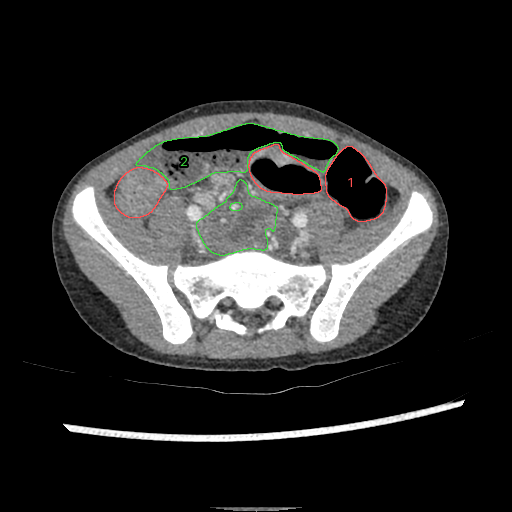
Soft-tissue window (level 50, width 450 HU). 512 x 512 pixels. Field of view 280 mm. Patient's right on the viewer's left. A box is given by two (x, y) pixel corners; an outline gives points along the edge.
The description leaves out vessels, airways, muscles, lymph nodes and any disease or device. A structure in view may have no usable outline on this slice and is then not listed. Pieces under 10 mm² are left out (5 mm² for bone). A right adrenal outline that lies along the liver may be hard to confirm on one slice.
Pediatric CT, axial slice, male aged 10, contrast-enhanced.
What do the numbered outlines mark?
1: large intestine
2: small intestine
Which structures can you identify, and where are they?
[{"structure": "large intestine", "location": ["outline (136, 167) (147, 168) (158, 173) (166, 181) (167, 186) (151, 212) (140, 217) (128, 217) (116, 208) (114, 204) (114, 190) (120, 178) (126, 172)", "outline (273, 144) (278, 144) (284, 153) (315, 171) (320, 179) (321, 190) (314, 193) (292, 194) (270, 192) (260, 188) (250, 175) (249, 160) (254, 152)", "outline (346, 146) (352, 146) (359, 151) (385, 184) (385, 206) (383, 212) (374, 219) (366, 221) (353, 219) (348, 211) (332, 200) (326, 192) (326, 171) (336, 155)"], "area": "23.4 cm²"},
{"structure": "small intestine", "location": ["outline (245, 123) (299, 136) (328, 139) (337, 145) (338, 150) (322, 172) (284, 151) (279, 142) (274, 142) (249, 154) (245, 172) (215, 172) (176, 189) (170, 189) (168, 180) (156, 169) (135, 164) (147, 151) (163, 141) (205, 136)", "outline (239, 179) (246, 183) (248, 192) (252, 196) (277, 207) (275, 227) (273, 231) (269, 228) (265, 230) (266, 249) (248, 248) (219, 255) (205, 246) (196, 228) (196, 222) (224, 202)"], "area": "30.7 cm²"},
{"structure": "bones", "location": ["outline (87, 187) (93, 188) (96, 207) (102, 221) (130, 253) (151, 265) (167, 266) (167, 282) (190, 319) (192, 333) (183, 343) (174, 344) (163, 336) (160, 317) (147, 294) (117, 260) (75, 220) (72, 211) (73, 201) (76, 195)", "outline (242, 252) (260, 252) (291, 265) (320, 265) (326, 278) (311, 297) (305, 313) (290, 315) (277, 329) (259, 331) (270, 324) (284, 307) (275, 295) (268, 296) (254, 308) (243, 308) (227, 295) (207, 316) (198, 317) (187, 296) (174, 283) (176, 268) (201, 266)", "outline (216, 312) (221, 315) (227, 314) (234, 322) (245, 327) (245, 333) (240, 334) (233, 330) (222, 329) (218, 327) (216, 325) (216, 320) (214, 317) (214, 314)", "outline (412, 192) (421, 194) (428, 203) (432, 212) (431, 224) (392, 250) (366, 275) (346, 304) (336, 336) (329, 341) (318, 341) (310, 332) (311, 318) (326, 294) (331, 280) (332, 265) (352, 263) (378, 246) (399, 223) (407, 209)"]},
{"structure": "skin surface", "location": ["outline (230, 100) (285, 101) (322, 112) (403, 156) (433, 183) (447, 215) (445, 267) (426, 314) (400, 341) (367, 357) (299, 370) (183, 369) (145, 361) (121, 351) (96, 334) (78, 314) (58, 275) (52, 247) (54, 214) (67, 184) (91, 160) (146, 128) (182, 110)"]}]